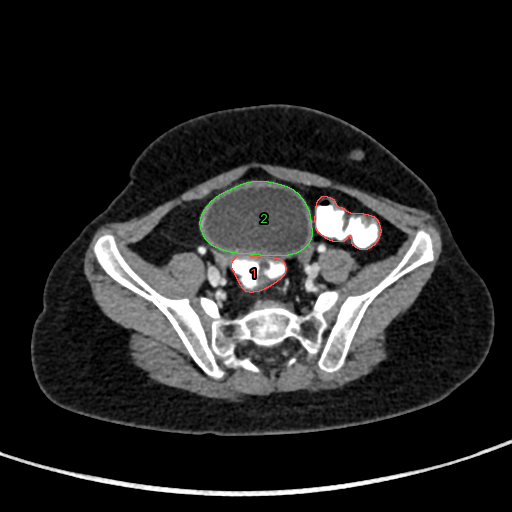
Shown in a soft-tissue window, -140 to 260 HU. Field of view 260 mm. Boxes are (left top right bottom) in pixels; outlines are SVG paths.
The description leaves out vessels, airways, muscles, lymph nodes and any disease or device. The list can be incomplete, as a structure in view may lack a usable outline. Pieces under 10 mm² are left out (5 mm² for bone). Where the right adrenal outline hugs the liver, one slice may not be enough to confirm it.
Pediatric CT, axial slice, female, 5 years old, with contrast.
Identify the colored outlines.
1: large intestine
2: urinary bladder
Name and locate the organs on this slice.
The large intestine is at outline M237 255L279 258L285 264V273L280 279L264 289L253 292L245 291L239 284L230 265L232 260Z; outline M321 196L334 199L339 207L351 213H363L374 216L378 220L381 229L379 238L375 244L367 249H359L352 245L349 236L344 241H332L317 232L314 221L315 206Z; 10.0 cm². Urinary bladder at outline M251 181L281 184L300 195L309 210L312 228L311 239L303 249L288 255L237 253L215 247L204 238L199 221L209 202L219 194Z; 17.7 cm². The gonads (ovaries) are at (214 253 229 267); (297 245 313 262). The bones are at outline M106 235L113 238L119 254L132 271L153 290L168 299L188 300L199 319L215 364L223 373L220 377L210 375L195 361L168 318L151 300L121 284L104 269L94 247L97 241Z; outline M325 292H335L337 298L322 313L325 326L314 353L294 337L286 336L268 345L246 338L235 345L232 353L237 361L248 360L257 371L240 364L227 366L215 353L212 347L214 320L204 310L202 298L211 300L222 318L236 321L266 308H281L301 316L312 310L318 297Z; outline M420 231L426 233L431 240L433 258L402 274L383 288L367 305L342 364L333 371L322 369L319 362L344 302L350 296H359L369 292L382 282L398 266Z. The skin surface is at outline M260 104L304 106L340 118L382 144L429 187L458 245L482 278L491 297L493 337L480 367L452 394L428 407L375 423L315 433L251 437L165 433L92 419L55 404L42 391L34 375L31 337L44 287L57 259L115 197L137 157L159 135L202 114Z.